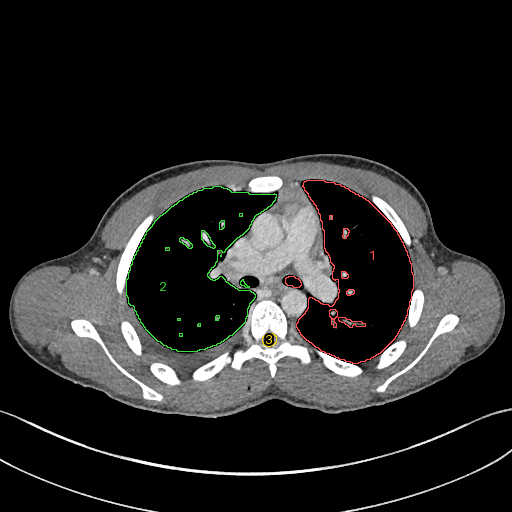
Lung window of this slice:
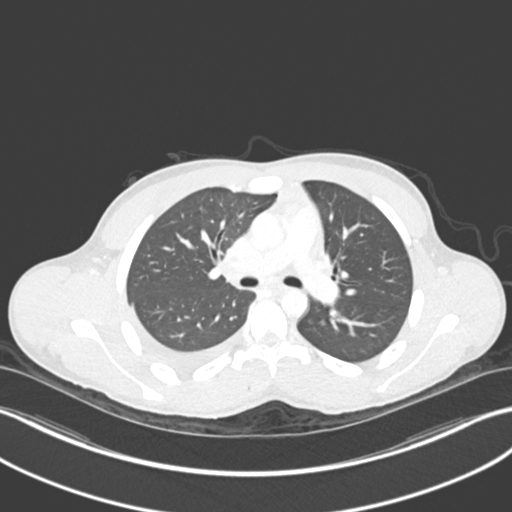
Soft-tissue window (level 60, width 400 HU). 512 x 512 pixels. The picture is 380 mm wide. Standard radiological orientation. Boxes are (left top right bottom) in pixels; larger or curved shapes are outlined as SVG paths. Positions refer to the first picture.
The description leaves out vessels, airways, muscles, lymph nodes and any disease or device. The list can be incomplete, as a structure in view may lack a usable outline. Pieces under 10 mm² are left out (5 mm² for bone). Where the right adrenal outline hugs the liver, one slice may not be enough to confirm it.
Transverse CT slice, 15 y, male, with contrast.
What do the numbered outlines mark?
1: left lung
2: right lung
3: spinal canal
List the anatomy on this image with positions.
- Right lung: outline M213 186L232 192L276 194L272 204L254 217L242 235L224 252L217 251V261L207 274L213 280L222 276L239 290H250L255 297L249 304L245 322L232 335L205 349L177 351L157 341L140 322L134 307L128 303L126 279L132 259L154 221L189 194Z with a hole M202 230L215 246L213 248L201 238Z with a hole M181 237L192 246L189 248L181 242Z; (240 279 249 287); 83.3 cm²
- Spinal canal: (262 333 276 346)
- Esophagus: (267 283 284 295)
- Thymus: (277 184 307 203); 2.3 cm²
- Left lung: (285 276 301 287); outline M306 180L334 182L368 200L397 231L411 263L413 289L405 320L395 338L380 353L365 361L352 363L325 353L306 340L296 327L308 307L309 297L331 306L339 291L338 280L332 278L334 266L324 248L320 215L302 186Z with a hole M331 309L337 312L334 318L329 315Z with a hole M339 317L365 325L353 324L350 327Z; 74.9 cm²
- Bones: outline M76 319H84L88 321L97 332L107 352L115 362L135 379L160 394L162 397L161 399L158 400L145 398L143 396V390L141 386L123 373L113 363L105 350L97 341L90 337L79 336L71 326V323Z; outline M150 216L152 218L151 221L143 233L133 253L125 276L123 287L121 292H119L116 285V274L122 254L136 229L145 219Z; outline M123 322H128L132 326L138 337L141 346V352L138 355L131 349L123 336L121 330V325Z; (151 363 179 385); outline M225 353L227 354V357L230 360L226 362L218 372L206 380H196L194 378L193 375L197 369Z; outline M285 342L292 346L304 347L307 350L309 361L305 363L299 357L285 355L275 362L276 370L273 376L270 373V365L266 361L258 357H252L244 360L238 369L232 366L234 355L237 352H245L254 344L258 345L264 350L265 347L276 349Z; (249 176 281 191); (251 300 286 339); outline M319 352L340 360L342 362L357 366L361 371L360 373L354 376H345L336 373L324 363V359Z; outline M374 197L383 200L396 213L407 230L410 240L409 243H407L404 240L393 223L373 201Z; outline M448 314H453L458 318V322L455 326L450 331L441 333L435 337L421 357L409 369L395 377L383 391H378L377 389L389 378L406 368L420 355L429 343L442 318Z; outline M399 341H403L405 343L403 351L389 365L379 368L378 365L382 354L391 345Z; (409 290 423 326)
- Skin surface: outline M312 154L357 156L396 171L420 193L439 239L452 250L478 260L493 273L503 294V320L497 335L483 352L435 383L389 403L332 413L272 399L228 415L200 417L133 407L97 389L70 381L35 361L16 340L10 323V302L21 278L34 267L70 254L85 244L112 203L141 179L188 162L231 160L257 164Z